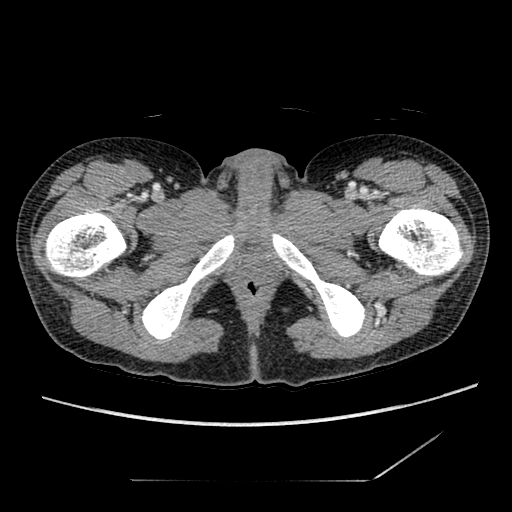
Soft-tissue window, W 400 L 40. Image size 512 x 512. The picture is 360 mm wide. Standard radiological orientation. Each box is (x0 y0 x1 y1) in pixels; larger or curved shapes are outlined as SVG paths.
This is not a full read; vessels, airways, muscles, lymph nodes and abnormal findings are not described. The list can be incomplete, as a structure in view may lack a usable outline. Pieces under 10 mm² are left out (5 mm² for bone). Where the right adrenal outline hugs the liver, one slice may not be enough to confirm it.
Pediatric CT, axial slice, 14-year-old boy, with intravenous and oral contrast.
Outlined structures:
Right proximal femur at outline M88 213H99L108 218L119 231L126 248L87 275L72 276L55 271L45 254V246L51 230L68 218Z. Rectum: (232 271 275 314). Left proximal femur: outline M404 209L434 212L442 215L452 224L462 251L459 261L453 268L439 275L417 273L379 248L378 240L382 232Z. Other bones: outline M230 235L233 238V248L225 263L212 273L204 275L192 286L179 322L171 334L163 339L152 335L142 321L144 310L148 304L164 290L184 283L192 270L211 248L217 242Z; outline M274 234L291 242L312 265L320 280L342 287L358 300L363 308L364 318L361 327L355 333L346 337L340 335L333 327L315 284L283 262L273 243Z. Skin surface: outline M369 134L410 136L438 148L471 177L485 204L489 223L485 267L463 318L438 346L397 363L341 379L295 386L251 383L216 387L135 375L84 361L60 347L44 328L18 262L16 228L27 193L41 174L65 152L92 140L133 136L174 146L208 170L230 156L251 149L269 150L294 167L303 168L328 146Z.